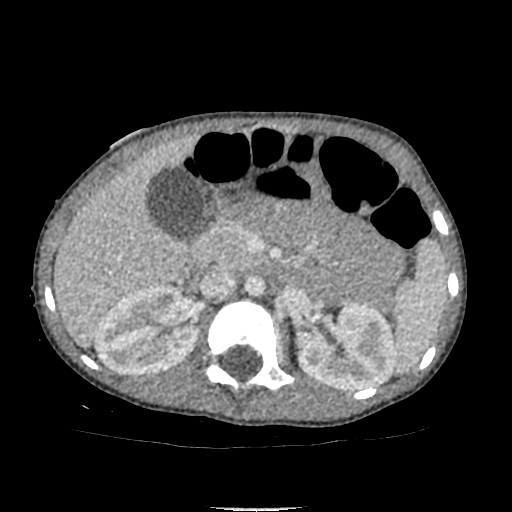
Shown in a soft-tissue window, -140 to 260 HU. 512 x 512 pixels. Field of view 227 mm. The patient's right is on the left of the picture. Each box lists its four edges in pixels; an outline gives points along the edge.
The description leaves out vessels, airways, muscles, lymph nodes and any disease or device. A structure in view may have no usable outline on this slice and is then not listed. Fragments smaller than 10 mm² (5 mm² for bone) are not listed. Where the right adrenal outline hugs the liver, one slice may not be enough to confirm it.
Axial CT image, boy aged 4, with intravenous contrast.
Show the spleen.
Outline (427, 238) (434, 241) (443, 254) (443, 306) (426, 349) (408, 370) (398, 375) (395, 372) (396, 291) (402, 281) (414, 280) (418, 246).
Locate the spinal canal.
At left=223, top=346, right=259, bottom=379.
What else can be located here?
- Liver: outline (194, 134) (197, 137) (191, 147) (177, 161) (149, 173) (141, 188) (141, 203) (149, 224) (161, 236) (186, 249) (179, 270) (168, 281) (137, 289) (118, 299) (99, 320) (89, 345) (79, 345) (60, 315) (54, 287) (54, 263) (68, 227) (98, 191) (142, 155) (164, 143); left=268, top=124, right=296, bottom=131
- Gallbladder: outline (167, 166) (179, 167) (194, 177) (205, 195) (205, 221) (199, 234) (190, 241) (179, 242) (164, 235) (150, 222) (144, 208) (143, 190) (146, 181) (153, 172)
- Stomach: left=245, top=164, right=316, bottom=204
- Pancreas: left=197, top=222, right=259, bottom=270
- Duodenum: left=176, top=251, right=207, bottom=288; left=257, top=263, right=283, bottom=283
- Small intestine: outline (229, 185) (238, 185) (247, 196) (259, 200) (296, 206) (308, 206) (320, 200) (348, 216) (363, 218) (378, 237) (405, 255) (391, 311) (385, 312) (363, 302) (318, 305) (297, 286) (288, 284) (285, 267) (280, 262) (280, 248) (268, 244) (254, 233) (248, 220) (230, 219) (217, 211) (215, 191)
- Large intestine: outline (258, 126) (285, 134) (341, 134) (376, 149) (418, 194) (432, 223) (431, 233) (412, 250) (395, 245) (378, 235) (364, 216) (338, 209) (324, 196) (313, 176) (294, 163) (280, 162) (257, 169) (241, 181) (230, 184) (207, 183) (181, 163) (198, 138) (208, 130) (250, 130)
- Right kidney: outline (161, 285) (173, 286) (181, 296) (177, 314) (161, 331) (167, 333) (181, 326) (195, 326) (199, 334) (194, 346) (175, 365) (152, 373) (123, 373) (105, 365) (94, 349) (94, 337) (102, 319) (126, 296)
- Left kidney: outline (356, 304) (377, 310) (387, 321) (393, 337) (394, 364) (389, 376) (381, 383) (352, 390) (329, 385) (308, 374) (299, 364) (295, 339) (298, 333) (315, 331) (334, 344) (334, 325) (340, 310)
- Bones: left=45, top=287, right=54, bottom=310; left=81, top=355, right=98, bottom=369; left=206, top=364, right=238, bottom=388; outline (234, 302) (250, 302) (263, 308) (269, 314) (278, 336) (275, 350) (277, 364) (283, 372) (293, 378) (291, 383) (283, 384) (276, 389) (248, 383) (263, 365) (262, 355) (248, 343) (236, 343) (216, 354) (211, 352) (208, 343) (210, 326) (220, 310); left=354, top=388, right=375, bottom=399; left=419, top=347, right=435, bottom=369; left=433, top=211, right=446, bottom=234; left=447, top=273, right=455, bottom=295
- Skin surface: outline (223, 112) (307, 112) (358, 119) (390, 130) (417, 154) (447, 206) (461, 240) (466, 267) (466, 302) (461, 327) (451, 350) (432, 377) (415, 392) (366, 417) (332, 427) (243, 426) (157, 411) (118, 398) (84, 379) (51, 345) (35, 308) (32, 274) (41, 230) (57, 200) (92, 163) (124, 136) (177, 118)